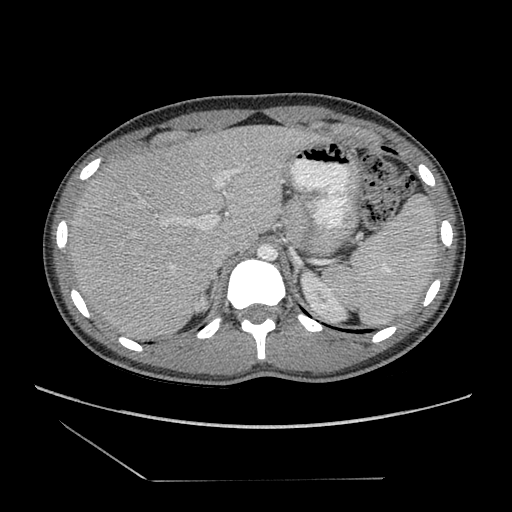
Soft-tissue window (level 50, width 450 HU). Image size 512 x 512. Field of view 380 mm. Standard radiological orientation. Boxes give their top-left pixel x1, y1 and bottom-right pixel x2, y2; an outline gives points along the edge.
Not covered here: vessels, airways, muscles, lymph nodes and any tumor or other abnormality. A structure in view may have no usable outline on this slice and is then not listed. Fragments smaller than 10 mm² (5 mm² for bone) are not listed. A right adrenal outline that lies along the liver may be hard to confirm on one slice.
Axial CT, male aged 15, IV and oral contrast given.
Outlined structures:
[{"structure": "vertebral canal", "location": ["outline [256, 303, 265, 305, 267, 309, 266, 318, 258, 323, 249, 320, 245, 314, 246, 307]"]},
{"structure": "liver", "location": ["outline [258, 125, 292, 128, 327, 137, 304, 145, 287, 157, 280, 206, 274, 221, 247, 247, 213, 270, 195, 297, 187, 320, 177, 331, 163, 337, 141, 338, 111, 328, 81, 293, 70, 258, 70, 222, 89, 181, 107, 161, 119, 154, 164, 150, 199, 134]"], "area": "area 176.7 cm²"},
{"structure": "spleen", "location": ["outline [416, 193, 428, 198, 435, 215, 436, 261, 433, 272, 408, 312, 389, 323, 367, 325, 360, 320, 356, 310, 344, 305, 321, 273, 328, 266, 348, 263, 352, 253, 387, 226]"], "area": "area 48.5 cm²"},
{"structure": "stomach", "location": ["outline [325, 142, 339, 142, 352, 148, 357, 155, 360, 177, 357, 229, 347, 242, 331, 250, 314, 247, 311, 217, 296, 197, 289, 175, 290, 158, 294, 152]"], "area": "area 32.7 cm²"},
{"structure": "pancreas", "location": ["outline [291, 196, 293, 196, 300, 203, 310, 221, 309, 241, 305, 249, 303, 250, 295, 248, 290, 243, 282, 222, 284, 206]"], "area": "area 6.2 cm²"},
{"structure": "large bowel", "location": ["outline [367, 151, 374, 152, 398, 164, 410, 172, 415, 181, 415, 188, 400, 200, 390, 220, 384, 226, 374, 230, 365, 225, 360, 208, 363, 188, 360, 158]"], "area": "area 16.4 cm²"},
{"structure": "right adrenal", "location": ["outline [214, 271, 216, 271, 217, 273, 217, 282, 213, 296, 210, 299, 212, 285, 211, 281, 204, 296, 202, 297, 201, 292]"], "area": "area 1.3 cm²"},
{"structure": "left adrenal", "location": ["outline [287, 249, 299, 266, 306, 267, 309, 270, 300, 271, 295, 282, 292, 278, 293, 268, 286, 254]"], "area": "area 1.3 cm²"},
{"structure": "right kidney", "location": ["x1=193 y1=298 x2=209 y2=313"]},
{"structure": "left kidney", "location": ["outline [308, 271, 315, 273, 331, 291, 338, 302, 346, 309, 348, 317, 344, 321, 333, 323, 323, 319, 310, 307, 300, 285, 300, 275]"], "area": "area 7.7 cm²"},
{"structure": "bone", "location": ["outline [62, 221, 65, 223, 67, 227, 68, 235, 64, 246, 60, 247, 58, 246, 56, 241, 56, 232, 58, 225]", "outline [72, 290, 75, 290, 81, 296, 86, 305, 89, 316, 85, 316, 73, 302, 71, 298]", "outline [98, 158, 99, 164, 96, 170, 87, 178, 82, 179, 80, 177, 81, 171, 90, 162]", "outline [121, 337, 126, 337, 134, 341, 141, 347, 141, 350, 136, 351, 125, 347, 119, 341]", "outline [216, 318, 218, 320, 218, 328, 215, 332, 208, 338, 199, 338, 197, 335, 198, 333]", "outline [247, 259, 264, 261, 271, 264, 279, 272, 285, 293, 275, 305, 270, 306, 264, 303, 253, 303, 238, 309, 228, 299, 228, 286, 232, 271, 238, 264]", "outline [246, 319, 253, 324, 260, 324, 267, 319, 270, 319, 275, 324, 275, 327, 272, 330, 268, 331, 265, 335, 265, 356, 262, 359, 260, 359, 257, 356, 256, 341, 253, 335, 250, 332, 244, 331, 241, 327, 242, 322]", "outline [300, 315, 306, 316, 314, 320, 321, 326, 321, 329, 312, 332, 307, 330, 298, 318]", "outline [392, 326, 395, 328, 395, 330, 390, 336, 378, 342, 372, 340, 374, 335, 380, 330]", "outline [421, 164, 424, 165, 432, 174, 434, 178, 433, 185, 427, 184, 420, 176, 418, 169]", "outline [436, 280, 439, 281, 439, 289, 433, 299, 427, 305, 424, 305, 423, 302, 426, 293, 432, 283]", "outline [444, 220, 446, 220, 449, 223, 452, 229, 452, 240, 449, 245, 446, 245, 441, 239, 440, 230, 441, 224]"]},
{"structure": "body surface (skin)", "location": ["outline [284, 92, 323, 94, 367, 106, 398, 124, 439, 163, 455, 194, 465, 232, 465, 253, 459, 282, 440, 320, 415, 346, 389, 363, 361, 375, 325, 383, 256, 377, 215, 387, 184, 385, 124, 371, 96, 355, 64, 321, 52, 297, 44, 269, 44, 227, 56, 191, 67, 172, 108, 133, 150, 110, 195, 98]"]}]